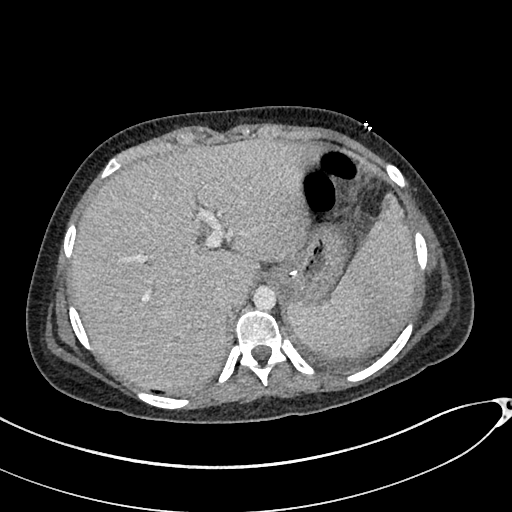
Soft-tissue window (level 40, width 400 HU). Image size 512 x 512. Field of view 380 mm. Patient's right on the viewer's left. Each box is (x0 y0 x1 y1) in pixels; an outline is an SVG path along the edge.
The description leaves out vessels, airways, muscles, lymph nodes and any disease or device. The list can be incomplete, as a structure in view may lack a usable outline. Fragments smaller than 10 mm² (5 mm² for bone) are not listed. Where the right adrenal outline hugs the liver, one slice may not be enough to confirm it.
CT, axial slice, female, 15 years old, contrast given.
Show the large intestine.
Outline M333 149L340 150L356 160L367 174L368 181L347 213L337 217L315 218L302 193L300 178L319 156Z; about 18.9 cm² on this slice.
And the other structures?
Spinal canal: (251 345 270 360)
Liver: outline M246 139L330 145L303 169L298 178L299 192L308 215L303 244L287 261L261 265L230 324L226 352L219 370L207 386L189 395L175 396L163 390L135 385L112 371L96 354L70 297L67 273L78 220L99 187L114 172L134 160L185 147L228 144Z; about 240.4 cm² on this slice
Spleen: outline M388 192L394 195L405 214L413 247L415 291L407 320L401 330L373 355L348 362L321 359L293 334L286 308L291 302L319 305L329 298L369 233Z; about 63.2 cm² on this slice
Stomach: outline M324 220L340 222L349 227L354 237L353 252L341 276L324 299L319 302L289 299L267 278V270L273 266L291 263L303 249L313 225Z; about 23.9 cm² on this slice
Skeleton: (64 226 75 256); outline M72 307L76 311L80 319L88 341L89 348H87L79 340L72 327L69 315L70 308Z; (102 159 119 177); outline M142 393L178 400H187V403L177 408L159 407L152 405L140 398L139 394Z; outline M257 310L265 312L274 319L281 343L283 344L285 340L290 342L300 357L313 370L311 374L298 370L281 346L279 350L285 359L269 364L271 348L264 343H258L252 347L250 353L257 362L256 367L260 369L270 368L266 385L249 366L240 362L242 358L241 352L228 378L222 382L219 380L232 348L240 344L236 331L238 321L244 314Z; outline M409 325L411 326V331L407 341L403 347L387 363L363 379H359L356 381H351L348 379L350 376L368 368L377 361L392 346L402 332Z; outline M389 165L395 167L400 172L404 182L403 185H399L388 175L387 167Z; (415 233 427 268)
Outer skin contour: outline M261 106H303L338 112L368 126L411 165L446 215L467 264L473 292V319L463 344L447 358L412 377L353 403L309 415H292L269 421L209 424L140 419L85 403L55 388L41 373L30 351L26 306L46 229L78 168L103 142L136 124L177 114Z